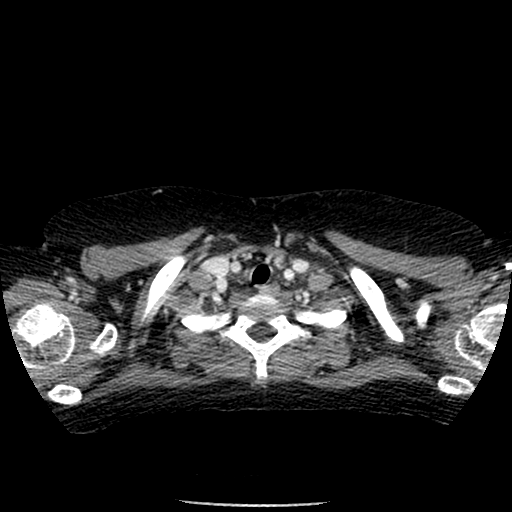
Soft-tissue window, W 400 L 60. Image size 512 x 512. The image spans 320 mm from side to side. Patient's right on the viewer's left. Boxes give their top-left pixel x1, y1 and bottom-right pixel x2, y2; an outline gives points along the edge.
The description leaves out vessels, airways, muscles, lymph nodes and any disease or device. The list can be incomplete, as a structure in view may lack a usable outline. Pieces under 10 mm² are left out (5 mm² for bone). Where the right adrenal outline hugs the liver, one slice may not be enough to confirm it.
Transverse CT slice, male aged 11, with intravenous contrast.
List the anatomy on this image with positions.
Spinal canal: x1=250 y1=325 x2=272 y2=340. The esophagus is at x1=260 y1=281 x2=279 y2=297. Bones at outline [39, 304, 45, 304, 67, 318, 74, 331, 73, 346, 70, 353, 59, 361, 48, 365, 31, 367, 27, 364, 16, 342, 14, 330, 20, 319]; x1=49 y1=384 x2=80 y2=403; outline [109, 324, 115, 329, 116, 332, 114, 344, 109, 349, 101, 353, 95, 351, 91, 347, 92, 343]; outline [172, 258, 179, 258, 182, 260, 181, 268, 172, 284, 166, 290, 165, 295, 159, 300, 157, 306, 154, 309, 149, 309, 148, 302, 152, 282, 158, 272]; x1=182 y1=314 x2=229 y2=332; outline [240, 316, 245, 316, 251, 320, 252, 323, 247, 328, 246, 333, 258, 344, 266, 343, 275, 336, 277, 330, 272, 325, 271, 321, 279, 316, 283, 316, 292, 325, 297, 326, 306, 332, 307, 335, 298, 336, 284, 343, 271, 353, 265, 363, 266, 373, 264, 376, 260, 376, 256, 372, 256, 360, 253, 354, 245, 347, 224, 335, 224, 333, 236, 323]; x1=251 y1=296 x2=271 y2=302; x1=297 y1=310 x2=345 y2=327; outline [355, 270, 360, 270, 366, 274, 380, 289, 383, 295, 387, 312, 401, 334, 401, 338, 399, 340, 393, 339, 388, 335, 357, 288, 352, 276]; x1=416 y1=304 x2=429 y2=323; x1=439 y1=374 x2=471 y2=395; x1=455 y1=304 x2=504 y2=370. Skin surface at outline [174, 185, 240, 196, 273, 196, 327, 189, 367, 190, 450, 210, 490, 234, 510, 234, 510, 299, 489, 360, 462, 406, 449, 420, 440, 423, 404, 415, 345, 410, 201, 410, 149, 415, 94, 433, 78, 433, 68, 428, 36, 387, 14, 340, 1, 298, 1, 242, 34, 244, 54, 214, 79, 200].